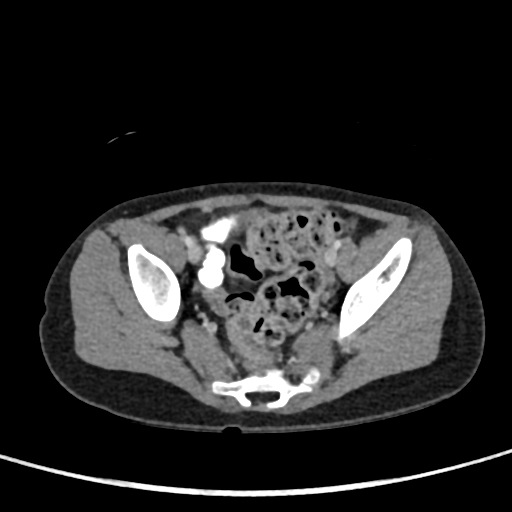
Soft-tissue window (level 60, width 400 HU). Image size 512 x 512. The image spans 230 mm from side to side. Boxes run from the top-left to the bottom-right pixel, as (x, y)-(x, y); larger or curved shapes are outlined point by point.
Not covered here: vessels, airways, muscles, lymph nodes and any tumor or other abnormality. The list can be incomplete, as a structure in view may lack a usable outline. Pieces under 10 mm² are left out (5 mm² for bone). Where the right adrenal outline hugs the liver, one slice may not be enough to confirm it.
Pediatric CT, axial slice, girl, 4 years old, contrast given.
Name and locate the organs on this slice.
Small bowel: outline (228, 214) (235, 214) (235, 224) (241, 231) (241, 235) (239, 237) (231, 236) (223, 244) (223, 282) (215, 287) (206, 288) (200, 283) (198, 278) (200, 268) (206, 256) (203, 243) (199, 236) (199, 228) (214, 218). Large bowel: outline (288, 209) (334, 209) (353, 214) (360, 221) (355, 232) (331, 240) (320, 253) (318, 263) (327, 280) (319, 316) (308, 319) (295, 333) (291, 333) (266, 308) (252, 283) (235, 279) (226, 271) (226, 243) (230, 239) (243, 242) (245, 229) (264, 214). The bladder is at (237, 208)-(264, 227). Rectum: outline (234, 289) (244, 289) (258, 297) (265, 310) (287, 331) (287, 337) (277, 349) (276, 360) (269, 367) (245, 368) (228, 339) (223, 301) (226, 294). Bone at outline (134, 244) (140, 244) (147, 252) (159, 258) (172, 271) (177, 280) (180, 292) (179, 307) (175, 316) (169, 321) (152, 318) (138, 301) (128, 266) (128, 249); outline (313, 370) (317, 371) (319, 375) (315, 382) (308, 385) (311, 389) (309, 391) (295, 393) (284, 405) (279, 407) (268, 407) (267, 405) (280, 398) (280, 393) (277, 390) (257, 389) (247, 391) (244, 393) (244, 396) (250, 404) (248, 406) (244, 406) (232, 395) (215, 392) (212, 386) (213, 383) (217, 381) (225, 383) (237, 382) (252, 376) (264, 377) (269, 371) (279, 371) (281, 373) (280, 376) (290, 386) (297, 387); outline (401, 238) (407, 238) (410, 241) (411, 252) (407, 267) (399, 283) (366, 321) (349, 335) (340, 339) (341, 310) (349, 289) (373, 269). Body surface (skin): outline (230, 181) (326, 184) (400, 200) (433, 217) (464, 258) (483, 307) (483, 350) (466, 385) (442, 402) (403, 415) (346, 427) (281, 433) (188, 431) (141, 425) (96, 408) (66, 390) (44, 358) (40, 321) (48, 282) (68, 247) (96, 218) (122, 202) (187, 186).